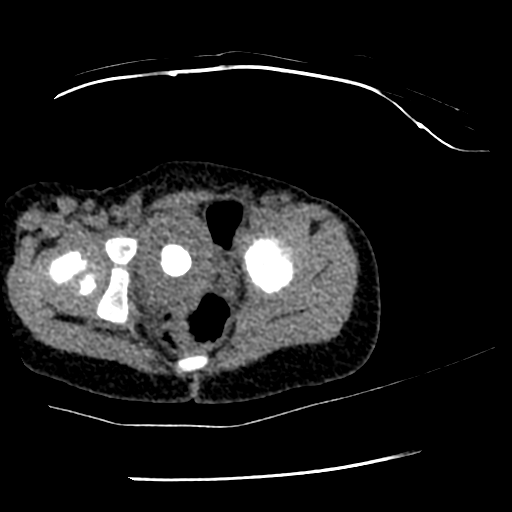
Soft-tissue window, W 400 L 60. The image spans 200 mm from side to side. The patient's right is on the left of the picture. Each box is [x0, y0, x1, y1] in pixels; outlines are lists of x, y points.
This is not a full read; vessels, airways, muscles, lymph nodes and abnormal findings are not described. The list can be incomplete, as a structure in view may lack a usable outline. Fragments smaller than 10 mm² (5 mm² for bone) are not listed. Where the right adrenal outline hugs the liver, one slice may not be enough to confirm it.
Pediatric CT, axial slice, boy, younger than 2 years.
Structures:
- Right femoral head: outline 73,251 78,252 87,261 87,271 95,275 95,288 91,292 84,295 79,290 79,282 76,278 73,277 60,284 53,279 50,273 51,265 55,259 63,254
- Gonads (testes): [126, 192, 142, 219]; [232, 187, 253, 197]
- Urinary bladder: outline 169,223 184,224 198,230 207,244 209,261 203,282 195,292 180,299 161,300 144,284 143,251 150,231 156,226
- Rectum: outline 201,290 215,290 229,300 233,311 233,323 229,335 219,346 207,351 178,356 168,355 156,339 154,325 158,314 191,298
- Large intestine: outline 220,200 236,200 243,206 243,218 232,246 233,256 242,277 240,290 235,299 231,299 220,289 203,287 211,266 211,251 209,241 201,228 201,213 205,205
- Other bones: [97, 267, 128, 322]; [105, 237, 136, 264]; [179, 356, 206, 370]; [244, 238, 293, 293]
- Outer skin contour: outline 174,160 211,162 276,178 336,205 359,225 375,258 381,309 375,344 369,356 353,372 335,381 261,399 202,405 142,403 104,397 47,377 26,362 8,317 1,308 5,304 0,271 0,240 5,210 1,210 1,206 15,192 36,182 55,181 98,188 122,182